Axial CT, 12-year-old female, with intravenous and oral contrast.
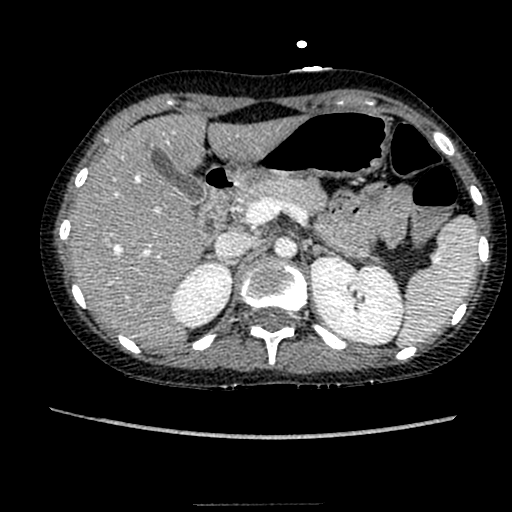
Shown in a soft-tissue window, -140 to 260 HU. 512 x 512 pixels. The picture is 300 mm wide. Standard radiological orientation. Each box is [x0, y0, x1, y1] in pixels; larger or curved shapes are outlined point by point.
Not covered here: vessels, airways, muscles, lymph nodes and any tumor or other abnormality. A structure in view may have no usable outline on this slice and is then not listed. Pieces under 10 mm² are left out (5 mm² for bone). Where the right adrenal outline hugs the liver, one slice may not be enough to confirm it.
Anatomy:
- Liver: outline 172,114 193,114 226,124 305,117 263,153 242,163 214,159 209,155 199,168 190,170 158,143 147,147 146,159 152,171 192,207 195,225 203,242 198,260 174,283 167,297 167,310 184,330 185,341 178,351 163,353 136,343 93,311 76,276 70,232 74,203 102,153 131,127
- Gallbladder: outline 152,145 161,147 183,171 205,187 206,196 200,203 195,205 189,202 152,169 148,159 148,149
- Right kidney: outline 207,262 218,262 229,270 231,274 229,297 223,307 207,322 196,327 184,327 178,323 172,314 170,298 179,283 192,269
- Duodenum: [198, 164, 235, 239]
- Pancreas: outline 269,178 317,179 325,191 327,198 326,204 319,212 310,215 299,205 285,199 272,196 259,196 249,203 245,217 241,218 237,213 237,207 245,193 254,184
- Stomach: outline 336,110 371,112 389,118 387,149 381,166 356,177 282,175 253,182 241,179 240,168 266,153 305,119 320,112
- Spinal canal: [254, 307, 287, 329]
- Left kidney: outline 324,257 346,262 356,270 363,265 374,265 389,274 402,302 401,323 389,341 381,344 362,343 340,334 325,322 314,301 310,275 312,262
- Small intestine: outline 378,181 394,188 400,184 407,184 411,188 405,236 394,248 378,241 367,257 353,261 323,242 315,233 312,223 327,207 329,197 337,190 346,189 357,193 366,185
- Large intestine: outline 399,120 413,124 422,132 442,156 458,185 454,209 420,248 413,245 410,229 414,181 394,174 388,158 390,135
- Spleen: outline 461,215 472,217 477,231 476,265 469,286 456,309 438,330 417,343 400,347 396,340 405,318 406,286 416,272 431,266 441,230
- Skeleton: [60, 222, 69, 237]; [72, 287, 84, 304]; [76, 170, 87, 185]; [120, 337, 137, 351]; [195, 335, 212, 349]; outline 288,268 297,270 302,275 305,281 306,298 304,303 299,308 285,309 274,305 255,307 246,300 246,296 251,298 263,298 267,296 276,296 281,294 293,280 293,276 288,270; outline 254,327 262,328 268,332 275,332 283,328 290,328 293,332 290,336 284,337 278,342 275,351 275,359 273,361 270,361 266,342 261,337 254,335 252,333 251,331; outline 318,327 324,328 339,338 343,342 343,346 339,349 336,349 328,345 317,331; [398, 348, 414, 359]; [434, 133, 453, 153]; [452, 306, 465, 322]; [470, 187, 481, 202]; [478, 238, 487, 259]
- Outer skin contour: outline 344,68 388,78 420,98 469,147 497,189 510,231 510,259 495,304 473,340 452,360 423,375 353,387 320,384 262,384 239,389 172,387 123,375 91,353 68,328 52,300 40,257 40,222 46,199 60,169 108,105 131,86 176,70 271,75